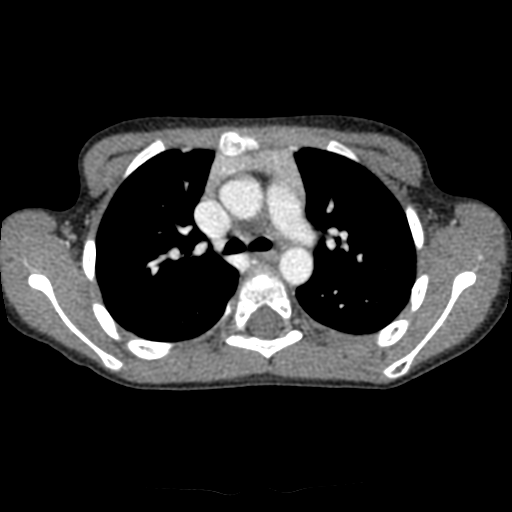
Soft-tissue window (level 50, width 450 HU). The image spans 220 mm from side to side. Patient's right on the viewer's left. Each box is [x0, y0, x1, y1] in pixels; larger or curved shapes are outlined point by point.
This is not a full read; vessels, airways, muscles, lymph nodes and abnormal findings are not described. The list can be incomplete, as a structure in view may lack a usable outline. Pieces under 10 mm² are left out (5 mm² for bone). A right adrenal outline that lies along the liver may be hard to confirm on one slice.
Axial CT image, male aged 5, IV and oral contrast given.
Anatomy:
Right lung at outline 167,151 182,154 207,151 211,154 203,189 193,207 192,220 177,225 176,230 183,237 196,236 192,256 197,258 211,252 227,263 237,277 235,288 221,314 208,328 181,339 158,340 137,334 112,315 98,281 96,258 100,225 117,191 138,168 with a hole 173,245 181,250 183,256 175,262 165,261 152,274 147,264. The thymus is at outline 269,149 288,149 290,151 303,186 305,194 303,201 285,181 273,175 257,171 233,173 218,186 214,197 209,197 206,194 208,178 215,156 236,158. Spinal canal at outline 262,308 273,311 281,320 281,327 274,337 260,337 254,333 250,326 250,320 252,316. Esophagus at [258, 251, 277, 261]. Left lung at outline 305,149 335,154 365,169 393,197 407,223 414,251 413,281 402,307 387,323 372,331 353,332 328,325 313,317 298,297 298,289 310,280 315,271 317,254 322,248 330,254 350,250 346,229 334,224 322,227 308,215 306,188 297,162 297,155. Bones at outline 33,273 41,274 48,279 52,287 56,301 66,317 95,346 118,360 122,364 119,368 113,369 108,367 100,356 65,324 50,299 41,290 33,288 28,283 28,278; [83, 240, 95, 279]; [93, 303, 118, 339]; outline 158,140 163,144 164,148 147,158 129,173 126,174 126,171 133,160 145,149; outline 134,339 166,343 170,344 170,347 167,353 163,356 159,358 146,359 136,355 128,347 128,343; outline 228,131 236,131 242,136 252,138 255,142 254,146 249,149 246,148 243,151 234,154 224,151 220,145 220,140 222,135; [226, 306, 230, 314]; outline 293,330 298,331 301,334 301,337 297,341 279,349 268,357 255,350 230,345 226,341 230,336 241,336 244,338 255,337 261,340 274,340 285,336; outline 263,274 277,279 282,284 286,298 289,302 290,314 287,318 284,318 264,302 249,315 243,326 239,328 236,324 235,315 239,301 240,289 254,276; [327, 141, 355, 158]; [378, 320, 408, 346]; outline 465,271 473,272 476,277 475,281 461,291 441,325 419,349 413,357 407,370 404,373 394,377 387,376 384,373 384,370 394,362 410,353 421,342 439,319 450,300 454,279 457,275; [406, 208, 423, 247]; [411, 275, 428, 311]. Skin surface: outline 310,114 366,118 399,130 417,145 433,177 443,188 486,204 510,225 510,302 492,328 472,347 414,379 387,388 248,386 155,390 129,387 107,379 26,335 11,321 1,304 1,220 27,208 58,208 68,204 78,188 81,152 98,132 123,121 152,116 243,118.